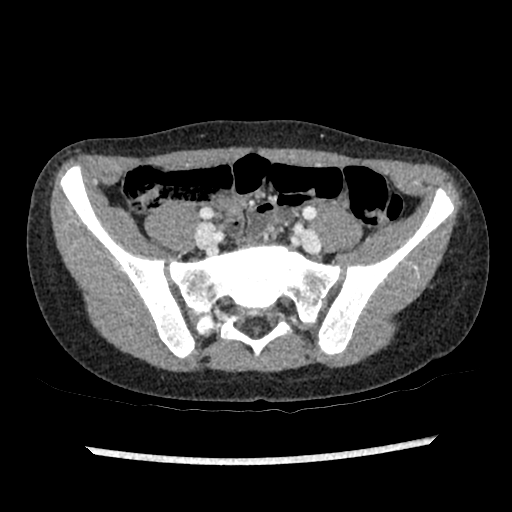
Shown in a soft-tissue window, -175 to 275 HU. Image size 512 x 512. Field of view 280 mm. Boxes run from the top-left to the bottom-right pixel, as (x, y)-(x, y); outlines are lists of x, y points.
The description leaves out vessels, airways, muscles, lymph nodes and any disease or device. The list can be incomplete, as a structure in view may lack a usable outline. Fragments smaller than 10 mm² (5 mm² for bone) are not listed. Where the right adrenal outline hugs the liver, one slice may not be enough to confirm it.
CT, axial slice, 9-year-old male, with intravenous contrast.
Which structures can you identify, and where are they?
[{"structure": "large intestine", "location": ["outline (226, 162) (233, 171) (232, 190) (216, 195) (204, 205) (166, 203) (149, 213) (138, 214) (130, 209) (120, 190) (123, 174) (138, 164) (147, 163) (166, 168) (198, 168)", "outline (349, 163) (363, 164) (381, 173) (391, 186) (402, 195) (405, 208) (397, 220) (385, 225) (373, 226) (357, 220) (351, 214) (346, 202) (346, 183) (342, 172) (342, 167)"], "area": "21.4 cm²"},
{"structure": "small intestine", "location": ["outline (247, 152) (257, 152) (272, 161) (293, 165) (338, 166) (344, 189) (331, 201) (303, 206) (291, 223) (272, 225) (256, 241) (233, 241) (226, 235) (222, 212) (213, 206) (213, 201) (217, 196) (233, 192) (235, 173) (232, 162)"], "area": "21.2 cm²"},
{"structure": "bones", "location": ["outline (74, 166) (80, 169) (95, 216) (113, 241) (133, 256) (164, 261) (163, 271) (170, 293) (194, 342) (193, 349) (186, 356) (177, 356) (160, 338) (155, 322) (133, 282) (121, 269) (121, 265) (116, 263) (110, 251) (81, 220) (67, 198) (60, 181)", "outline (257, 246) (283, 246) (318, 264) (339, 267) (338, 278) (321, 299) (314, 321) (302, 321) (295, 301) (285, 294) (264, 308) (242, 306) (227, 294) (213, 301) (208, 311) (197, 313) (186, 303) (170, 275) (169, 266) (173, 261) (196, 262)", "(197, 315)-(213, 333)", "outline (224, 316) (228, 318) (233, 316) (235, 317) (235, 320) (232, 323) (232, 325) (239, 332) (253, 340) (261, 339) (267, 335) (281, 321) (285, 322) (289, 326) (290, 330) (270, 340) (260, 350) (257, 355) (254, 349) (248, 343) (237, 339) (224, 338) (221, 336) (220, 332) (216, 328) (216, 325) (219, 323) (223, 324) (225, 322) (223, 317)", "outline (439, 188) (451, 200) (454, 207) (452, 212) (411, 249) (378, 284) (358, 316) (345, 348) (338, 353) (326, 353) (318, 343) (318, 334) (329, 309) (342, 289) (348, 267) (375, 264) (398, 250) (419, 229)"]},
{"structure": "skin surface", "location": ["outline (215, 120) (309, 122) (380, 142) (426, 150) (457, 168) (477, 197) (489, 247) (483, 299) (473, 324) (459, 344) (442, 357) (389, 385) (355, 395) (291, 403) (204, 403) (152, 397) (101, 379) (69, 355) (41, 313) (28, 268) (28, 211) (41, 171) (55, 154) (76, 142) (140, 136)"]}]